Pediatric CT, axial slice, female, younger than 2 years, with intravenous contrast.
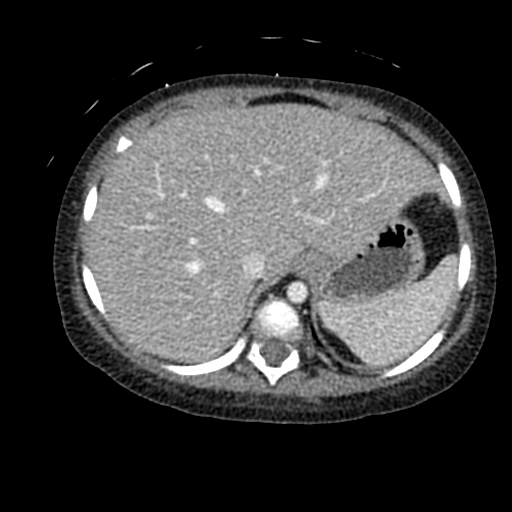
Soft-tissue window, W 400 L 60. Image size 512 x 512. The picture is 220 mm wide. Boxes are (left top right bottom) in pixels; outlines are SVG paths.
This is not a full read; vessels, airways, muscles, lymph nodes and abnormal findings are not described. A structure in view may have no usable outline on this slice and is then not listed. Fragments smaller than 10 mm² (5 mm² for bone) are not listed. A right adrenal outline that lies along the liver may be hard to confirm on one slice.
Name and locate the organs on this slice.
Liver: outline M269 106H296L338 114L389 131L432 167L451 200L447 202L433 188L413 191L387 217L338 256L311 245L299 247L289 256L287 270L261 275L254 281L245 297L243 312L234 332L206 361L177 360L137 349L112 328L89 264L92 226L104 183L136 140L160 122L218 108Z
Spinal canal: (262 338 289 364)
Esophagus: (292 249 330 270)
Spleen: outline M450 254L456 256L454 284L439 323L424 341L393 363L374 364L362 359L320 316L318 301L343 310L387 304L425 278Z
Stomach: outline M393 217L405 218L419 234L424 255V268L420 275L398 294L370 305L344 307L321 296L319 281L322 274L360 238Z
Bones: (83 267 104 312); (84 187 97 220); (117 137 131 151); outline M240 339L243 340V347L237 356L230 363L219 369L207 373L188 375L177 373L167 367L193 366L217 359L229 352Z; outline M254 343L259 346V354L263 358L266 366L271 368H279L293 350L296 351L298 357L296 366L279 376L274 383H271L268 377L248 357L252 349V345Z; (259 302 297 334); outline M439 332H441L442 336L438 344L420 362L402 372L393 375L385 374L404 362L435 334Z; (440 164 460 206); (458 244 470 287)
Skin surface: outline M230 72L324 78L383 88L426 109L457 141L477 176L487 206L495 249L496 286L491 318L481 348L466 372L444 391L406 409L336 423L230 421L185 413L136 395L93 366L75 349L64 329L56 298L53 246L60 203L78 160L100 128L144 94L180 80Z